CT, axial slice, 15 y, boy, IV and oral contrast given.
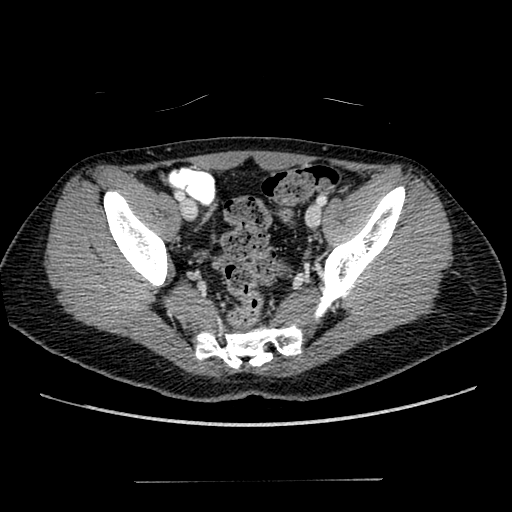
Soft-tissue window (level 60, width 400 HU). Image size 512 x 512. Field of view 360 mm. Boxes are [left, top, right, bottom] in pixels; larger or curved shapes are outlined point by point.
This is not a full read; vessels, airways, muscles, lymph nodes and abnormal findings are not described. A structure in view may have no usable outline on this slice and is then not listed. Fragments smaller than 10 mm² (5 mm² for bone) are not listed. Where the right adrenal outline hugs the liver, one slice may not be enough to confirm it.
Outlined structures:
- Small intestine: outline 182,166 200,171 205,171 213,176 215,180 215,193 211,203 203,204 183,189 175,187 169,182 168,175 170,171 173,168; about 6.1 cm² on this slice
- Large intestine: outline 312,164 336,168 342,175 341,183 332,193 316,192 309,200 295,205 290,221 278,213 273,215 268,229 270,242 277,248 287,273 278,276 273,284 260,285 263,307 246,313 241,301 228,290 223,276 211,266 221,253 217,235 232,227 224,219 223,201 228,196 252,194 267,204 268,200 259,188 267,175; about 41.4 cm² on this slice
- Rectum: outline 235,306 243,306 256,311 259,319 256,326 246,330 240,330 232,327 226,319 226,313 229,309; about 3.3 cm² on this slice
- Skeleton: outline 114,191 124,198 133,214 164,243 167,271 165,279 160,285 151,282 132,266 120,251 111,234 104,208 104,197 107,192; outline 292,325 301,333 300,352 289,355 283,354 270,340 262,346 262,350 271,353 272,358 259,366 254,366 249,362 254,356 248,354 236,356 241,361 237,368 229,365 218,355 209,355 201,359 196,356 196,347 201,343 197,337 202,333 211,335 219,347 224,349 228,344 227,334 245,334 264,329 288,328; outline 400,186 405,193 404,202 388,242 345,293 332,299 317,315 317,310 326,294 326,280 322,275 325,262 336,247 335,245 345,243 358,234 383,197
- Outer skin contour: outline 222,136 296,138 387,152 419,163 445,187 493,248 508,287 507,303 500,318 475,337 382,382 347,395 314,402 247,397 207,405 171,399 85,369 46,350 12,325 1,295 1,255 28,215 69,168 103,152